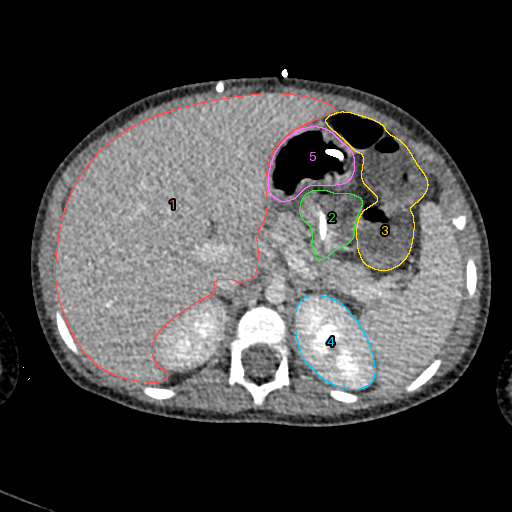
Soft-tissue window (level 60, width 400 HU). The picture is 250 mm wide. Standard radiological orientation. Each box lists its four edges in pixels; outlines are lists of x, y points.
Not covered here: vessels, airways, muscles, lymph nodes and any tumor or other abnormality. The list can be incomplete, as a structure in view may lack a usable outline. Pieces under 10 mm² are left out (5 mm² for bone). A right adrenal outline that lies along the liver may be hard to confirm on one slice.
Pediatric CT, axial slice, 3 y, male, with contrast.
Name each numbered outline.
1: liver
2: small intestine
3: large intestine
4: left kidney
5: stomach
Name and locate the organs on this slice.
- Liver: outline (260, 93) (311, 97) (328, 103) (334, 109) (290, 132) (271, 155) (265, 178) (266, 214) (256, 238) (258, 260) (255, 275) (242, 282) (218, 279) (214, 282) (212, 294) (186, 308) (159, 331) (151, 352) (156, 363) (167, 372) (163, 381) (137, 381) (104, 370) (84, 353) (72, 335) (56, 289) (55, 261) (60, 223) (77, 179) (103, 147) (143, 120) (200, 102)
- Right kidney: outline (207, 300) (221, 302) (226, 310) (225, 328) (215, 349) (204, 361) (189, 369) (173, 370) (161, 365) (154, 353) (154, 344) (159, 334) (181, 314)
- Spinal canal: left=243, top=346, right=276, bottom=377
- Stomach: outline (310, 126) (329, 130) (348, 147) (354, 157) (353, 174) (345, 183) (310, 185) (295, 198) (280, 201) (271, 195) (267, 185) (273, 155) (288, 136)
- Pancreas: outline (281, 213) (289, 213) (299, 219) (303, 228) (305, 240) (313, 253) (313, 259) (304, 260) (298, 257) (283, 246) (275, 238) (272, 233) (272, 225) (276, 217); outline (326, 260) (350, 262) (363, 266) (369, 271) (378, 285) (396, 290) (398, 294) (396, 297) (389, 300) (369, 301) (351, 287) (332, 284) (326, 280) (320, 268) (321, 263)
- Left kidney: outline (309, 295) (327, 296) (338, 301) (357, 320) (367, 337) (374, 360) (375, 374) (368, 385) (359, 389) (339, 387) (320, 377) (303, 359) (296, 338) (295, 311) (300, 300)
- Left adrenal gland: left=296, top=281, right=317, bottom=293
- Small intestine: outline (312, 190) (350, 193) (362, 200) (362, 206) (354, 225) (353, 238) (319, 261) (316, 259) (311, 244) (312, 231) (299, 213) (303, 196)
- Large intestine: outline (341, 111) (362, 115) (382, 124) (407, 147) (427, 179) (425, 193) (410, 208) (414, 229) (409, 253) (399, 265) (388, 270) (366, 265) (358, 252) (358, 218) (377, 197) (362, 181) (362, 155) (325, 122) (329, 115)
- Spleen: outline (425, 201) (433, 202) (441, 210) (457, 243) (462, 272) (459, 307) (447, 336) (430, 361) (404, 381) (380, 387) (374, 351) (360, 317) (367, 310) (398, 299) (420, 271) (420, 207)
- Bones: left=57, top=316, right=75, bottom=349; left=146, top=388, right=172, bottom=399; outline (260, 307) (268, 308) (279, 316) (284, 326) (283, 335) (276, 344) (259, 341) (248, 345) (241, 351) (240, 362) (243, 369) (243, 378) (246, 382) (257, 386) (267, 384) (275, 378) (284, 358) (287, 362) (288, 381) (285, 385) (269, 391) (258, 403) (244, 384) (230, 380) (230, 374) (232, 367) (232, 344) (238, 337) (239, 323) (247, 312); left=332, top=390, right=354, bottom=402; left=409, top=362, right=438, bottom=390; left=454, top=216, right=465, bottom=228; left=466, top=261, right=475, bottom=292
- Skin surface: left=1, top=319, right=19, bottom=400; outline (248, 76) (279, 79) (295, 76) (348, 86) (382, 98) (420, 122) (457, 165) (485, 227) (491, 264) (491, 295) (479, 346) (461, 376) (442, 393) (398, 413) (348, 425) (300, 427) (256, 422) (208, 423) (154, 415) (101, 397) (75, 383) (56, 360) (36, 313) (30, 250) (38, 207) (57, 167) (87, 134) (137, 100) (185, 84); left=496, top=358, right=510, bottom=419